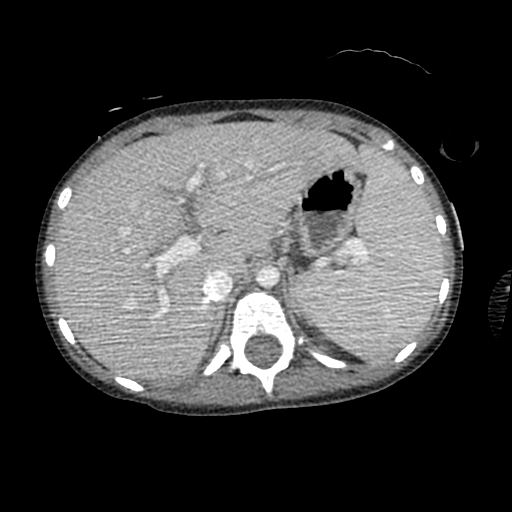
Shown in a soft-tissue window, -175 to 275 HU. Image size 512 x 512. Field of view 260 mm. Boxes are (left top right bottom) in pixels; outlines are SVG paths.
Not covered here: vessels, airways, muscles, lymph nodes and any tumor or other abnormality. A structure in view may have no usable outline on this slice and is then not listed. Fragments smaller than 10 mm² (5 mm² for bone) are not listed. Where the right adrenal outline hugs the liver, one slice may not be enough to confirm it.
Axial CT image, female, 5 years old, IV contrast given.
Anatomy:
Spinal canal: outline M257 335L270 336L276 340L278 344V353L273 362L266 365H259L254 363L249 357L247 352V344L250 339Z
Liver: outline M238 123L293 125L333 134L354 148L359 164L337 160L307 174L291 194L288 211L275 235L243 275L223 268H214L206 273L201 284V296L222 309L211 341L190 373L178 379L165 380L139 379L120 373L84 346L62 304L56 254L60 225L67 206L78 186L93 170L133 142L200 127Z
Spleen: outline M364 143L388 152L406 169L431 210L440 248L439 286L427 321L406 345L378 359L359 357L343 347L308 316L293 292L294 280L306 270L348 268L361 265L368 259L357 227L367 182L360 148Z
Stomach: outline M336 163L350 164L364 173L353 227L345 240L322 255L312 258L303 250L297 236L293 211L294 196L312 173Z
Left adrenal gland: outline M290 270L293 271L290 285V293L294 303L307 322L300 317L299 319L302 327L295 319L290 307L287 287V272Z
Skeleton: (45 245 55 265); (58 188 71 208); (58 318 74 343); (116 377 142 391); (204 344 230 374); outline M259 292H263L277 301L294 338L292 355L288 364L274 375L271 389L268 392L257 376L251 373H242L238 367H232L234 350L230 343V337L234 326V312L241 299L249 294Z with a hole M257 331L275 335L283 346L280 358L267 369H260L252 365L243 353L247 339Z; (314 353 344 367); (395 342 415 362); (411 166 423 184); (436 215 446 234); (439 278 448 302)
Outer skin contour: outline M226 98H309L349 106L388 126L435 173L453 205L461 229V291L447 334L433 354L407 376L374 393L329 405L269 409L237 415H181L120 399L97 389L83 379L58 350L36 290L38 234L56 185L97 138L124 120L164 104Z